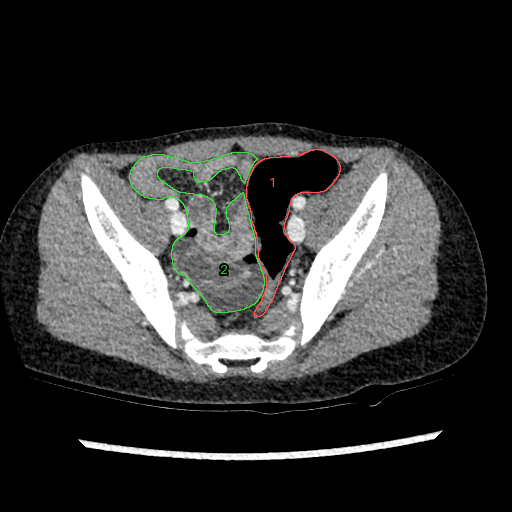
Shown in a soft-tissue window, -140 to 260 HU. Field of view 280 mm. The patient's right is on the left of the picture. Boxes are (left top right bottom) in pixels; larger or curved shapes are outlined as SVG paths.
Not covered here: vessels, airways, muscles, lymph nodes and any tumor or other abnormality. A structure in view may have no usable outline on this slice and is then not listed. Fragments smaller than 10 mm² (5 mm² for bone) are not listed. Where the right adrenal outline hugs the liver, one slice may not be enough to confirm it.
Transverse CT slice, 9-year-old male, with intravenous contrast.
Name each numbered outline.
1: large intestine
2: small intestine
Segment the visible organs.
Small intestine at outline M231 152H248L257 158L244 183L232 167L200 182L194 179L190 170L162 167L157 172L158 177L174 189L202 194L213 201L216 208L214 231L217 234L229 229L226 207L240 193L244 194L255 237V254L264 277L263 290L249 307L215 312L172 263V245L188 228L183 204L173 196L162 199L144 197L132 187L129 173L139 159L151 154L199 162Z; 32.1 cm². Large intestine: outline M313 149H321L334 156L340 165L339 174L326 190L301 192L291 199L284 228L295 249L267 309L256 316L254 311L266 287V274L258 258L256 233L246 199L249 175L254 165L264 158L296 155Z; 20.1 cm². The bones are at outline M82 175L95 184L128 233L158 261L167 281L170 305L175 317V347L158 333L132 298L122 275L98 243L83 203Z; outline M184 322L190 333L205 344L229 334L253 335L264 342H273L282 337L291 326L294 327V333L289 337L295 344L285 358L270 360L260 372L252 371L250 368L261 359L259 356L247 359L220 357L217 360L227 369L219 373L214 371L209 364H199L187 354L185 351L187 341L181 336V325Z; outline M381 173L386 175L387 189L379 227L352 270L344 291L328 311L319 329L302 344L303 287L315 257L347 223Z. The skin surface is at outline M264 122L397 142L420 156L448 184L469 218L485 272V317L469 351L447 369L422 379L369 387L340 399L298 405H191L154 401L63 381L28 366L18 349L1 298L0 239L1 226L32 182L57 158L86 144L137 140L195 128Z.